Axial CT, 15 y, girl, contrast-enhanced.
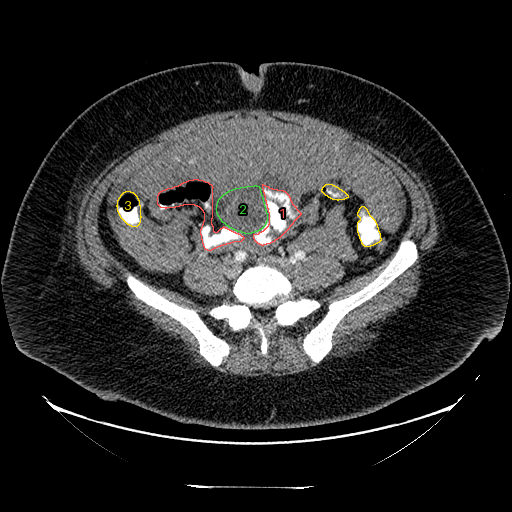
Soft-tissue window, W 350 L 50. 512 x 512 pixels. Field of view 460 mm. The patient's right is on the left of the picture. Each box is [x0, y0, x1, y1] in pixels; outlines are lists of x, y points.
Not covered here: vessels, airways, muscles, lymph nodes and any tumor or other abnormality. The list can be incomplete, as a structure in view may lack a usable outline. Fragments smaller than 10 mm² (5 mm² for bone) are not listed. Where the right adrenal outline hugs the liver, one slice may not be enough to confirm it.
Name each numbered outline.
1: small bowel
2: bladder
3: large bowel
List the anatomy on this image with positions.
Large bowel: [116, 191, 141, 226]; [321, 184, 348, 200]; [357, 206, 381, 246]
Small bowel: outline 193,179 203,180 213,187 211,219 213,230 216,232 223,226 243,236 244,238 241,241 234,241 207,250 203,246 200,234 204,213 198,206 184,204 165,208 157,204 157,195 160,191; outline 262,184 273,189 285,191 289,195 292,203 301,213 280,237 270,243 263,245 257,243 253,238 253,234 257,234 262,231 269,223 269,213
Bladder: [216, 185, 267, 233]
Bone: outline 131,276 169,302 194,311 211,333 227,344 229,348 228,353 222,357 220,363 218,365 213,365 200,353 198,339 180,321 139,298 128,284 128,279; [211, 305, 251, 329]; [233, 266, 290, 303]; [260, 329, 267, 353]; [276, 299, 319, 324]; outline 405,241 412,242 416,247 417,256 414,262 385,287 345,314 332,332 331,348 320,360 315,361 304,349 303,344 306,337 325,318 332,303 355,294 377,278
Body surface (skin): outline 200,62 232,62 249,71 268,62 301,62 337,68 383,86 423,114 445,138 470,176 502,245 511,273 511,287 498,332 446,377 373,413 338,423 284,431 230,431 171,421 133,405 105,401 25,355 18,348 9,323 2,294 1,266 17,212 41,162 69,124 109,92 154,72